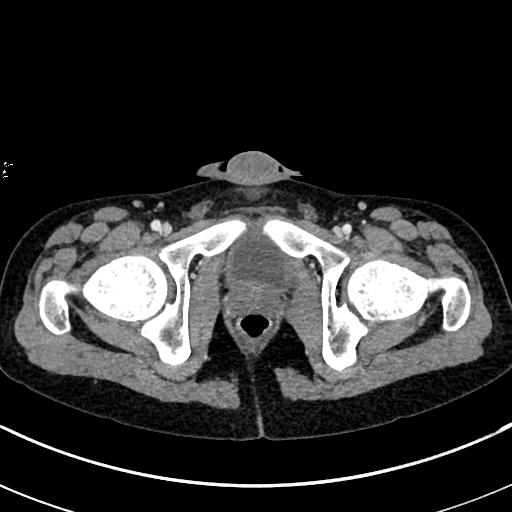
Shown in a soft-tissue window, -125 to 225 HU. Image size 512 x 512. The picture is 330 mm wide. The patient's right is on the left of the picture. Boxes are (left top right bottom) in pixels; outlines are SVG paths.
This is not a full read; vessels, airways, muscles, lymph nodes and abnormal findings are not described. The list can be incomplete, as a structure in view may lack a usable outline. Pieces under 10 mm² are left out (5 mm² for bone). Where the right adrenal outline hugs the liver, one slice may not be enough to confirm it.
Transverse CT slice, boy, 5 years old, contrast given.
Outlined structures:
- Right proximal femur: outline M132 255L154 262L165 279V298L152 315L139 320L113 317L99 310L82 293L70 291L62 296L67 306L69 329L57 334L45 325L39 308L45 284L62 280L81 285L102 266Z
- Gonad (testis): (198 164 218 175)
- Urinary bladder: outline M250 233L267 236L283 253L290 273L289 283L285 288L280 290L235 288L225 282L224 265L231 247L239 238Z
- Prostate: outline M236 290H255L272 292L276 294L278 298V306L272 312L234 311L230 306L229 300L230 296Z
- Rectum: outline M253 312L264 314L272 322L270 329L263 336L254 342L242 336L236 329V322L239 317L244 314Z
- Left proximal femur: outline M370 261L395 264L423 278L462 280L470 298L467 317L455 330L444 328L442 298L446 291L440 288L428 293L421 306L408 315L384 320L366 319L350 301L347 288L354 272Z
- Other bones: outline M234 220L243 223L244 228L223 250L210 256L196 253L186 265L189 284L190 353L179 364L167 363L161 359L154 343L141 333L147 322L158 316L167 304H173L176 300V281L168 265L159 255L164 248L172 244L217 224Z; outline M273 220L289 223L310 233L349 259L335 284L336 306L341 307L345 304L367 331L355 345V360L341 370L331 367L322 355L321 293L327 270L311 253L296 257L284 251L264 229L266 224Z
- Outer skin contour: outline M250 151L272 157L304 180L322 188L344 194L424 200L461 217L489 248L510 291V371L481 389L423 415L401 419L371 431L294 442L266 439L195 441L137 431L43 397L1 374V270L17 243L34 224L50 212L75 202L179 188L198 178L193 173L200 165L229 160Z